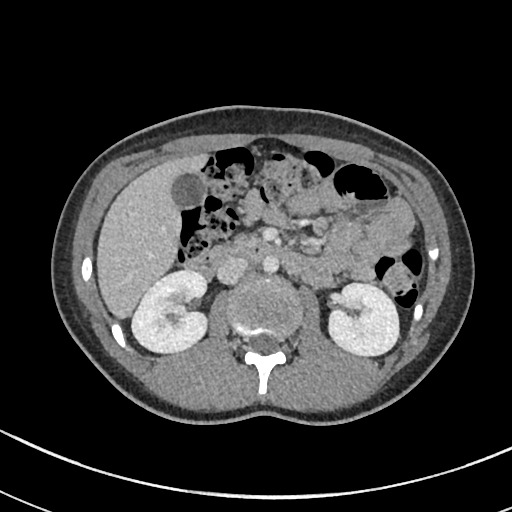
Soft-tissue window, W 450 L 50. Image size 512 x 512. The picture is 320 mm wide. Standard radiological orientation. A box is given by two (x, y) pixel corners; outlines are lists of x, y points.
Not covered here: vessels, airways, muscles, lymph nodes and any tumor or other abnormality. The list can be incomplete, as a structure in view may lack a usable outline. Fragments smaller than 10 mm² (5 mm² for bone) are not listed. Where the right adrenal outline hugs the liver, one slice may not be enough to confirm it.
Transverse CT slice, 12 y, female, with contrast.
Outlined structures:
Liver: outline (205, 152) (208, 154) (198, 169) (178, 171) (169, 180) (169, 199) (178, 215) (171, 264) (147, 287) (126, 317) (116, 317) (104, 301) (97, 276) (98, 237) (108, 208) (130, 182) (147, 170)
Right kidney: outline (179, 270) (196, 272) (206, 282) (205, 292) (188, 301) (185, 310) (202, 312) (208, 321) (207, 330) (201, 339) (187, 349) (174, 353) (155, 353) (143, 347) (134, 337) (131, 331) (132, 315) (143, 295) (159, 279)
Gallbladder: (170, 171)-(206, 208)
Large intestine: outline (240, 145) (249, 147) (255, 156) (256, 166) (249, 189) (237, 202) (241, 219) (239, 227) (229, 239) (216, 243) (194, 259) (175, 266) (180, 211) (195, 208) (208, 195) (208, 183) (199, 170) (212, 151); outline (310, 149) (322, 150) (335, 160) (335, 169) (332, 174) (314, 190) (301, 189) (289, 195) (275, 207) (267, 205) (260, 196) (257, 178) (270, 152) (282, 150) (299, 158) (306, 150); (373, 248)-(424, 309)
Duodenum: outline (259, 242) (268, 242) (277, 246) (290, 248) (300, 253) (305, 259) (304, 267) (298, 271) (289, 271) (284, 267) (280, 260) (272, 254) (266, 255) (257, 263) (253, 263) (239, 255) (231, 255) (219, 264) (212, 278) (208, 279) (189, 265) (212, 249) (223, 244) (250, 247)
Pancreas: (238, 237)-(259, 246)
Small intestine: outline (348, 162) (375, 170) (385, 181) (390, 194) (409, 204) (414, 216) (413, 238) (401, 253) (382, 253) (374, 260) (373, 281) (351, 280) (335, 287) (316, 289) (295, 275) (306, 267) (306, 256) (316, 257) (325, 247) (335, 215) (321, 213) (311, 217) (293, 217) (289, 230) (263, 222) (246, 227) (242, 203) (247, 193) (256, 188) (266, 206) (277, 208) (296, 192) (313, 192) (341, 164)
Spinal canal: (250, 333)-(278, 354)
Left kidney: outline (355, 282) (376, 286) (395, 305) (399, 324) (398, 336) (393, 347) (381, 355) (362, 356) (350, 353) (338, 346) (328, 331) (328, 319) (333, 310) (343, 310) (353, 318) (357, 318) (362, 313) (363, 307) (347, 301) (341, 292) (345, 286)
Bones: (82, 258)-(91, 280); (112, 324)-(125, 346); (236, 324)-(269, 334); outline (249, 351) (252, 351) (262, 356) (267, 356) (280, 351) (285, 356) (285, 361) (283, 363) (277, 363) (270, 370) (266, 384) (266, 391) (263, 394) (259, 393) (258, 391) (259, 374) (256, 366) (253, 363) (247, 364) (245, 361) (245, 355); (414, 305)-(421, 319); (429, 248)-(437, 259)
Skin surface: outline (231, 105) (321, 110) (377, 128) (423, 155) (441, 173) (455, 195) (473, 251) (474, 279) (467, 313) (453, 341) (428, 373) (399, 399) (374, 413) (333, 425) (309, 425) (269, 416) (212, 425) (174, 421) (143, 408) (116, 388) (76, 343) (60, 316) (51, 282) (54, 235) (64, 204) (85, 170) (109, 147) (134, 132) (182, 114)